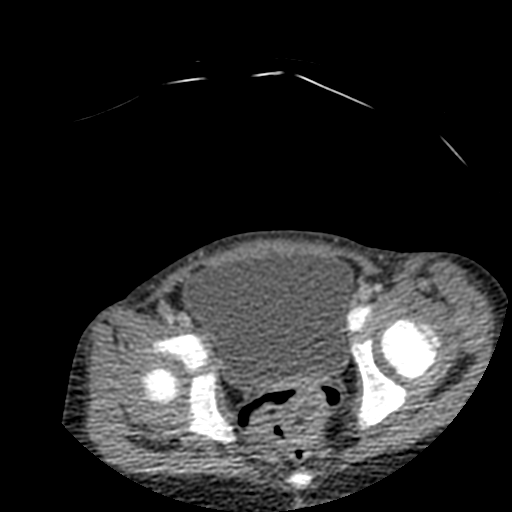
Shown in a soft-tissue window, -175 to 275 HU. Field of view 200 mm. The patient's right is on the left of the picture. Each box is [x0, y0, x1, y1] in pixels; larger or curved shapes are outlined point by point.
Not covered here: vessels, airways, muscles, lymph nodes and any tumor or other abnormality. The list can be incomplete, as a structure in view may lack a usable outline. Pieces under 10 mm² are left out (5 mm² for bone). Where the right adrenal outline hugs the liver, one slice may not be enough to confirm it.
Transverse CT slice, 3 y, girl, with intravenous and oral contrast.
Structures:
Urinary bladder at outline 278,248 327,252 351,268 353,281 344,315 348,362 340,370 276,386 234,387 226,380 211,338 186,308 183,286 193,275 224,259. Rectum: outline 319,379 337,382 343,398 326,446 317,456 286,463 238,433 234,412 245,397 265,389. Right proximal femur: [144, 368, 179, 403]. Left proximal femur: outline 402,319 423,321 439,340 438,353 434,362 424,373 414,378 404,376 393,369 386,361 381,347 381,339 385,330. Other bones at outline 187,334 194,336 197,339 197,342 201,346 201,348 205,352 205,356 202,359 203,363 194,369 190,369 187,367 179,355 171,353 166,349 155,345 156,343 166,339 175,338; outline 209,374 212,374 215,378 213,382 215,407 223,421 231,427 231,429 224,432 227,435 231,434 233,438 229,441 214,439 205,434 188,429 194,421 192,416 194,414 190,412 191,403 187,401 191,396 192,379 199,376 205,377; [289, 474, 310, 483]; [348, 307, 370, 330]; outline 368,340 371,341 371,353 375,366 385,377 400,386 406,395 404,401 397,409 391,411 380,421 363,427 360,423 362,419 358,415 362,407 363,380 352,347 354,344 362,344. Skin surface at outline 258,230 309,230 389,250 457,254 482,266 497,281 507,298 507,307 487,364 461,408 418,453 390,473 314,508 278,511 198,508 121,473 93,453 72,432 64,415 70,368 84,331 105,308 189,252 221,238.